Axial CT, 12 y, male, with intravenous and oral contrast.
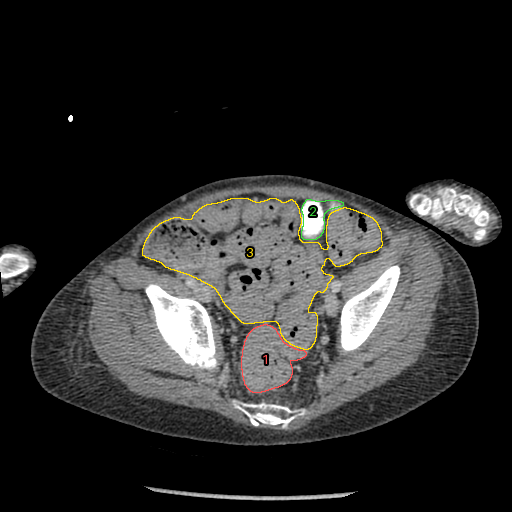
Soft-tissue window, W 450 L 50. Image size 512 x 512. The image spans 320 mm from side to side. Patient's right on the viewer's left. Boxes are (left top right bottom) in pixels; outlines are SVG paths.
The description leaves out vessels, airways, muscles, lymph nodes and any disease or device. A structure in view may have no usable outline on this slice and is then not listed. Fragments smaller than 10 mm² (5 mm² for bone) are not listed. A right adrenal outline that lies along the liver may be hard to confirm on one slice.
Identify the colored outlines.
1: rectum
2: small intestine
3: large intestine
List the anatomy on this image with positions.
Small intestine: outline M306 199L316 201L338 200L343 202V205L332 208L324 214V229L321 235L316 239H303L301 237V230L303 225V215L301 208Z. Large intestine at outline M230 198H248L256 202L269 198L282 202L292 199L301 217L299 238L303 242H318L324 249L328 246L326 225L331 212L346 207L377 222L382 241L377 250L361 253L340 266H335L328 258L325 260L321 269L333 277L323 292L318 291L314 295L308 308L309 312L317 315L316 337L310 348L303 349L286 341L275 321L241 322L213 287L142 255L146 238L159 223L173 217L190 219L202 206Z. The rectum is at outline M263 324L275 328L285 343L296 349L304 350L306 355L300 359L290 361L292 374L286 383L265 391L252 392L244 384L242 376V349L248 333L253 328Z. Bones: (0 253 28 277); outline M151 284L159 286L171 296L193 299L205 309L212 328L215 347L213 357L216 362L214 366L201 367L197 363L193 365L186 363L167 343L158 329L153 306L146 293V289Z; outline M234 400L245 404H259L263 401L266 404L286 407L290 410H302L304 414L303 416H298L294 419H291L285 426H283V423H264L254 417L253 419L258 423L257 425H254L251 422L250 417L246 413L237 409L234 406Z; outline M392 266L399 268V276L389 303L366 339L356 348L345 350L341 345V312L344 305L352 297L367 289Z; outline M444 188H451L458 193L469 196L475 202L479 203L482 210L488 213L490 218L484 228L485 232L480 239H476V232L483 228L467 214L459 215L452 208L448 211H444L438 217H434L432 215L431 208L423 215L411 207L410 201L414 194L423 193L428 195L433 201L441 197L438 190Z. The skin surface is at (0 245 34 289); outline M268 174L316 180L397 210L404 206L408 194L416 186L441 179L466 184L493 203L500 218L499 231L487 243L463 250L475 287L479 322L471 357L453 383L415 409L371 429L310 443L280 446H235L153 433L72 405L40 384L31 361L34 331L52 299L77 274L147 216L179 196L218 180Z.